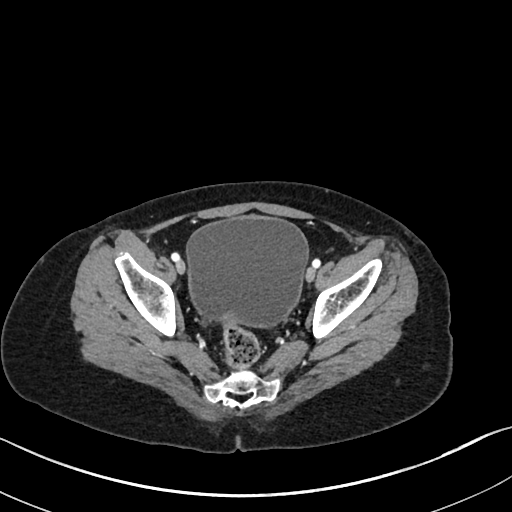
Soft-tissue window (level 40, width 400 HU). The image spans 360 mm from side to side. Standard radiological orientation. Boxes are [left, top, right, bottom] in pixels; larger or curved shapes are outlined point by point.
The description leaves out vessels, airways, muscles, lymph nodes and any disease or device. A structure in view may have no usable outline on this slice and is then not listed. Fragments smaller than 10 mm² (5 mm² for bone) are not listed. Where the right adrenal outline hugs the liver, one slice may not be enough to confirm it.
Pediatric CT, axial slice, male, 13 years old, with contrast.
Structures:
| Label | Position |
|---|---|
| Bladder | outline 243,215 262,215 289,222 301,231 307,243 308,255 299,296 287,314 271,326 245,324 229,317 207,319 194,306 190,296 188,239 203,226 |
| Rectum | [222, 320, 260, 369] |
| Bone | outline 126,252 140,267 164,281 171,289 175,309 175,330 172,335 166,335 154,327 138,311 128,295 115,263 115,260; outline 243,371 253,373 262,382 278,380 279,384 275,396 270,400 264,399 257,403 241,407 238,405 232,407 227,405 222,399 219,399 214,403 211,403 206,399 204,393 204,387 206,385 217,384 224,381 232,374 with a hole 226,391 240,394 253,391 254,395 243,404 239,404 234,400 226,398 224,395; outline 375,259 381,262 381,268 373,287 365,299 327,334 319,338 316,337 312,330 312,322 318,296 324,290 349,278 368,262 |
| Body surface (skin) | outline 258,180 302,182 357,198 399,221 429,249 447,278 453,344 449,383 432,405 383,431 331,445 206,453 103,433 48,411 14,390 1,370 1,324 29,271 52,246 75,231 161,196 212,184 |